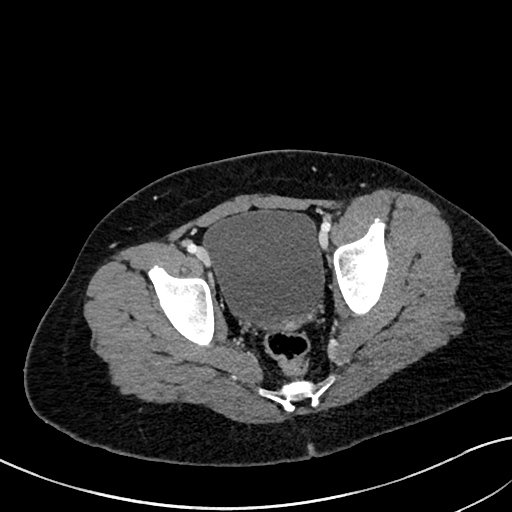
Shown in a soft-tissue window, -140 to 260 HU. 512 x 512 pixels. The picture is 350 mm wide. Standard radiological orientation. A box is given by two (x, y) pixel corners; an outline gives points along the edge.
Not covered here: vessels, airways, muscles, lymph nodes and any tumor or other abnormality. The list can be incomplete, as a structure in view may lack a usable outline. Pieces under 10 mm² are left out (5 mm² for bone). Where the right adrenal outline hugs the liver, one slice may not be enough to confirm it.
Axial CT, female, 10 years old, contrast given.
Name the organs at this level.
Urinary bladder, rectum and uterus and cervix.
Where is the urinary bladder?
Outline (249, 210) (293, 211) (312, 219) (325, 276) (323, 300) (312, 313) (263, 327) (240, 317) (228, 305) (203, 236) (213, 224); 52.6 cm².
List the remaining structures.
Rectum: outline (270, 330) (298, 332) (308, 339) (310, 343) (310, 350) (307, 354) (307, 358) (310, 363) (305, 374) (299, 377) (286, 375) (280, 369) (278, 363) (267, 353) (264, 347) (264, 336); 7.9 cm²
Uterus and cervix: (279, 318)-(308, 329)
Bones: outline (156, 265) (172, 277) (199, 278) (207, 284) (212, 302) (214, 329) (212, 337) (206, 345) (193, 342) (181, 334) (165, 314) (148, 273); outline (330, 376) (333, 379) (333, 381) (318, 396) (317, 403) (315, 405) (312, 405) (312, 398) (310, 396) (307, 396) (296, 401) (291, 401) (290, 404) (294, 408) (291, 411) (285, 409) (284, 406) (278, 401) (270, 397) (264, 396) (260, 393) (260, 390) (277, 392) (281, 390) (284, 386) (291, 384) (293, 382) (307, 382) (311, 384) (316, 384); outline (376, 218) (384, 225) (383, 239) (388, 261) (387, 271) (377, 301) (365, 313) (359, 314) (353, 311) (344, 299) (337, 281) (333, 258) (339, 247) (362, 238)
Skin surface: outline (283, 149) (349, 154) (391, 164) (466, 211) (511, 249) (511, 386) (327, 457) (247, 469) (180, 467) (121, 457) (83, 445) (40, 418) (32, 409) (24, 388) (28, 348) (38, 324) (96, 225) (130, 195) (167, 174) (234, 156)